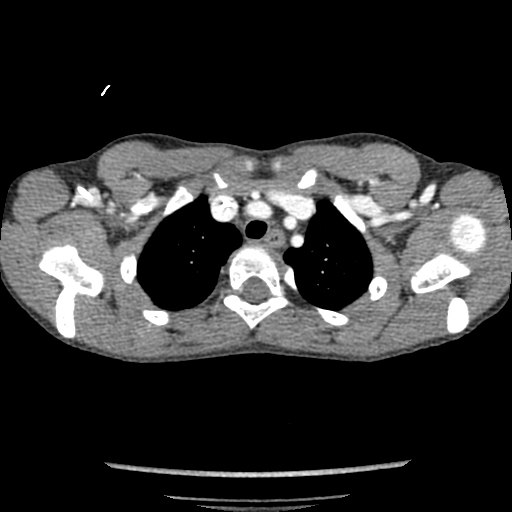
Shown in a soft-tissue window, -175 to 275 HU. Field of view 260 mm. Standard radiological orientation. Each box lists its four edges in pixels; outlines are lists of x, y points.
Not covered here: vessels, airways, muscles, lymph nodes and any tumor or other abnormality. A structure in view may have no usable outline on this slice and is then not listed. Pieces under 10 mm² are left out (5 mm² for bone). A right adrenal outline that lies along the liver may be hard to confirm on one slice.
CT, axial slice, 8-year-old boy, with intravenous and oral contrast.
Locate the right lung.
Outline (202, 196) (211, 218) (220, 224) (231, 224) (241, 241) (219, 267) (213, 288) (202, 300) (180, 309) (161, 307) (138, 279) (138, 262) (158, 227) (176, 211).
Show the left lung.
Outline (322, 201) (328, 202) (359, 233) (371, 261) (371, 276) (365, 290) (338, 309) (321, 307) (309, 301) (298, 289) (294, 268) (284, 258) (289, 249) (304, 245) (310, 222).
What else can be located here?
- Spinal canal: left=243, top=278, right=267, bottom=301
- Esophagus: left=268, top=230, right=284, bottom=247
- Skeleton: outline (65, 245) (73, 246) (79, 258) (88, 267) (99, 272) (102, 279) (102, 286) (96, 295) (91, 296) (79, 292) (75, 294) (73, 298) (75, 333) (72, 337) (64, 336) (56, 325) (56, 300) (64, 286) (59, 279) (39, 267) (46, 252) (55, 247); left=120, top=256, right=136, bottom=282; left=144, top=310, right=167, bottom=325; left=164, top=187, right=192, bottom=213; outline (232, 295) (237, 296) (241, 301) (250, 305) (259, 305) (267, 302) (271, 298) (278, 297) (282, 297) (285, 299) (286, 303) (284, 306) (274, 310) (251, 327) (237, 312) (229, 308) (224, 303) (224, 299); outline (245, 248) (262, 249) (273, 262) (278, 273) (278, 283) (281, 288) (280, 295) (272, 293) (265, 281) (257, 275) (249, 276) (238, 288) (234, 288) (231, 285) (229, 270) (232, 260); left=284, top=268, right=295, bottom=287; left=298, top=170, right=316, bottom=188; left=319, top=310, right=346, bottom=325; outline (337, 195) (341, 196) (349, 203) (355, 214) (363, 222) (365, 228) (362, 231) (353, 224) (334, 204) (335, 197); left=369, top=276, right=386, bottom=300; outline (440, 254) (446, 254) (463, 264) (469, 270) (469, 273) (467, 275) (456, 277) (450, 280) (441, 288) (417, 293) (411, 286) (412, 277) (425, 263); left=447, top=298, right=468, bottom=332; left=451, top=215, right=484, bottom=251
- Outer skin contour: outline (357, 132) (388, 136) (433, 158) (484, 170) (498, 181) (510, 209) (510, 297) (498, 311) (465, 335) (434, 347) (366, 362) (242, 354) (178, 362) (137, 363) (84, 351) (60, 341) (42, 328) (1, 286) (1, 211) (14, 182) (30, 170) (86, 156) (118, 138) (139, 133) (271, 148)